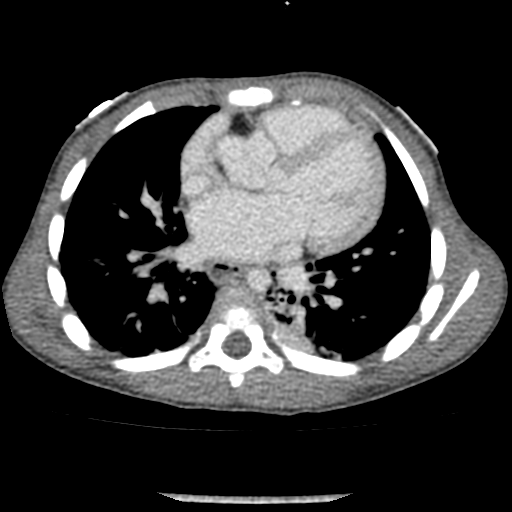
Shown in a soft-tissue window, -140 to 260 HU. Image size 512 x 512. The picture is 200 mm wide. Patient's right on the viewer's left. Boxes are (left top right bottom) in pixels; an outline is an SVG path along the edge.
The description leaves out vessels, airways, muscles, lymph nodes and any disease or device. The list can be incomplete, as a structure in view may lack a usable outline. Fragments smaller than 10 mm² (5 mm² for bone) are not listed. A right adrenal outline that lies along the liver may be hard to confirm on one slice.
Axial CT, 3 y, boy, IV and oral contrast given.
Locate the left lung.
Outline M378 137L390 146L413 188L427 226L429 261L423 292L409 318L382 344L354 356L343 345L335 348L331 332L321 333L315 324H310V315L316 309L337 315L351 299L334 292L336 285L346 277L331 267H320L318 263L344 252L353 261L358 260L371 256L376 249L373 245L359 247V244L378 225L388 195V164Z.
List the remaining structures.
- Spinal canal: (222 333 251 358)
- Right lung: outline M181 107L211 108L179 151V192L171 211L180 215L185 236L177 243H168L153 250L130 248L125 253V260L131 267L132 276L149 280L145 296L149 306L170 303L166 281L172 272L192 285L197 282L193 275L200 274L211 286L212 298L205 317L178 344L166 349L154 347L132 355L122 345L110 348L97 339L70 299L60 260L66 218L82 178L114 136L142 118Z with a hole M144 185L156 198H162L167 224L163 231L154 225L151 214L139 202V193Z with a hole M132 311L142 314L140 331L135 328V319L126 316Z
- Heart: outline M295 100H317L339 106L352 114L375 140L385 174L382 206L375 223L357 242L324 257L248 263L206 253L191 238L181 208L180 155L185 144L206 118L219 110L254 108Z
- Esophagus: (207 259 244 285)
- Skeleton: (47 266 65 306); (48 215 63 259); (61 159 85 200); (62 314 89 349); outline M187 345L189 346V348L179 362L154 370L133 372L119 368L114 363L116 360L145 357L156 353H163L176 350Z; outline M148 101L151 102L155 110L153 113L139 117L126 126L115 131V128L126 116Z; outline M235 306L249 311L252 317L251 321L261 328L267 347L282 363V368L278 373H274L262 365L254 366L243 373V379L238 386L231 384L230 373L218 365L206 364L198 371H193L189 364L190 358L208 342L212 327L215 324H225L224 316L228 310Z with a hole M236 328L242 329L252 344L250 352L238 360L227 356L220 347L229 332Z; (228 87 272 106); outline M285 348H288L294 352L302 351L307 354L327 360L352 364L357 369L353 374L346 376H334L310 372L294 366L292 364L290 357L285 352Z; outline M436 284L441 285L443 293L433 315L426 323L420 326L417 336L404 351L392 359L386 361L384 360L383 355L391 340L407 327L420 324L422 320L421 304L428 290Z; outline M385 128L388 129L404 147L420 173L427 192L428 201L426 205L422 203L402 161L385 131Z; outline M474 270H476L479 275L477 284L473 292L454 312L439 335L435 339L431 340L429 338L431 333L450 310L468 276Z; (431 228 446 278)
- Outer skin contour: outline M295 71L325 72L354 80L400 108L429 138L457 209L510 272V302L483 344L452 369L407 389L353 407L294 416L194 410L147 401L65 375L29 353L16 338L1 308L4 303L1 275L26 232L56 155L77 125L102 103L157 82Z